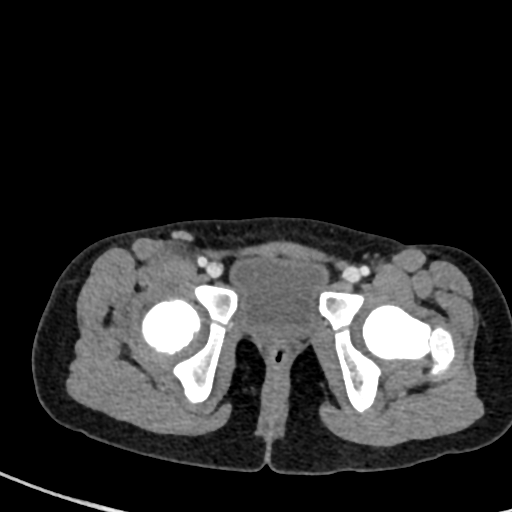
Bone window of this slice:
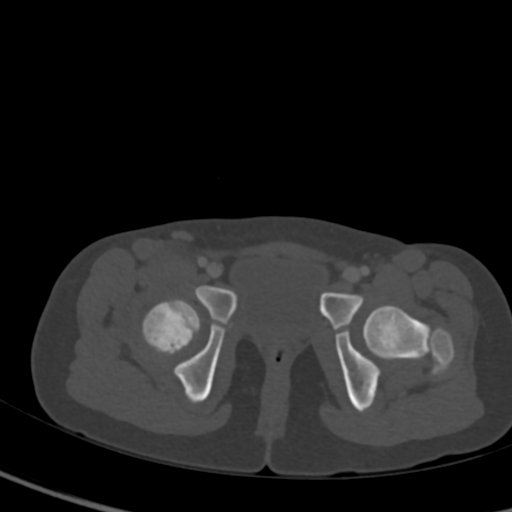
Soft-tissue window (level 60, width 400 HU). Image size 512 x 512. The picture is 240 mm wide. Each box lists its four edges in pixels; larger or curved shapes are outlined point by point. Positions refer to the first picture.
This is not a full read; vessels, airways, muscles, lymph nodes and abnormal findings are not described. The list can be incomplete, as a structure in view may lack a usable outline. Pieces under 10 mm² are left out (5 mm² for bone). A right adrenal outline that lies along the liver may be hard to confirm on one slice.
CT, axial slice, female aged 5, contrast given.
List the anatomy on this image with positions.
| Label | Position |
|---|---|
| Bladder | outline (249, 257) (301, 260) (318, 263) (326, 268) (328, 279) (319, 294) (314, 324) (309, 331) (304, 332) (291, 324) (258, 327) (245, 325) (240, 310) (240, 297) (230, 275) (236, 262) |
| Rectum | left=270, top=343, right=292, bottom=365 |
| Head of the right femur | outline (167, 299) (181, 299) (187, 302) (197, 312) (200, 323) (193, 338) (185, 346) (171, 354) (162, 353) (151, 347) (145, 340) (142, 332) (142, 321) (146, 313) (154, 305) |
| Upper left femur | outline (384, 304) (397, 306) (433, 329) (440, 327) (449, 332) (453, 342) (454, 356) (445, 370) (431, 374) (434, 364) (430, 353) (420, 358) (383, 358) (374, 355) (368, 349) (362, 334) (364, 322) (373, 309) |
| Remaining bones | outline (213, 322) (224, 328) (225, 331) (215, 367) (212, 386) (209, 394) (204, 400) (192, 402) (185, 394) (184, 387) (173, 372) (173, 369) (180, 362) (189, 359) (205, 346) (210, 334) (210, 326); outline (204, 285) (229, 289) (233, 291) (236, 295) (236, 308) (226, 323) (222, 323) (212, 319) (207, 308) (196, 297) (195, 289) (199, 286); outline (323, 292) (355, 294) (361, 296) (363, 298) (363, 301) (347, 325) (334, 329) (330, 321) (319, 310) (320, 295); outline (345, 329) (349, 332) (349, 339) (353, 347) (371, 360) (380, 371) (373, 401) (369, 407) (363, 411) (358, 411) (352, 405) (348, 397) (336, 350) (335, 335) |
| Body surface (skin) | outline (267, 216) (316, 219) (403, 242) (446, 245) (477, 260) (510, 300) (510, 432) (473, 451) (403, 469) (294, 478) (267, 472) (219, 473) (143, 459) (90, 441) (68, 431) (50, 417) (34, 386) (32, 347) (48, 298) (64, 269) (79, 253) (109, 236) (172, 222) |